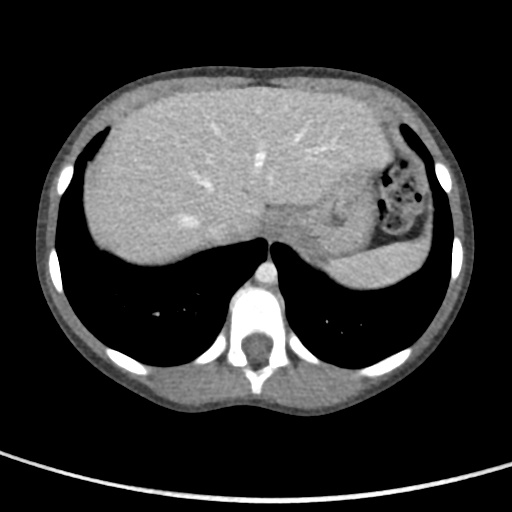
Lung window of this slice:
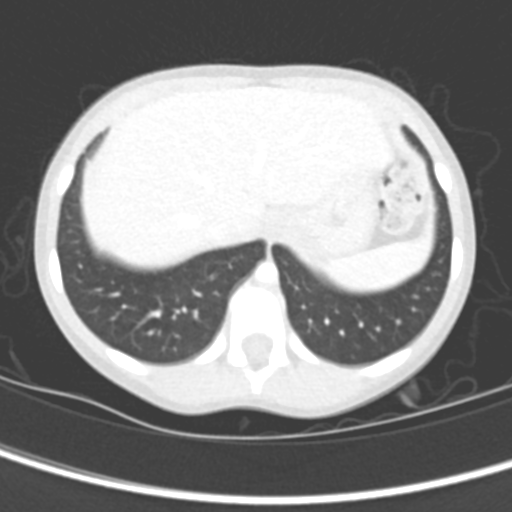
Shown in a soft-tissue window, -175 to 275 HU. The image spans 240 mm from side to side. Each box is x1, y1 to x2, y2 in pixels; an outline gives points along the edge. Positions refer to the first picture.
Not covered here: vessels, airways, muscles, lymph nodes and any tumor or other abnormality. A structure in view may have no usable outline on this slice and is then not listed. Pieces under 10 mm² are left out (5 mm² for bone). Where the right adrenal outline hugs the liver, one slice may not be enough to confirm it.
Axial CT image, 5 y, girl, with contrast.
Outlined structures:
Right lung at outline [101, 133, 104, 133, 101, 142, 85, 160, 79, 198, 85, 231, 98, 252, 134, 268, 153, 270, 179, 264, 215, 248, 253, 240, 265, 243, 265, 257, 230, 295, 223, 322, 213, 340, 200, 353, 181, 363, 147, 363, 111, 347, 84, 324, 64, 290, 56, 250, 60, 203, 74, 177, 77, 160]. Liver: outline [240, 87, 332, 92, 360, 98, 376, 112, 392, 157, 372, 174, 363, 171, 350, 173, 313, 202, 271, 203, 263, 212, 259, 231, 248, 239, 198, 249, 158, 264, 129, 262, 103, 249, 86, 215, 84, 182, 88, 165, 101, 151, 113, 126, 164, 96]. Spinal canal at x1=243 y1=334 x2=271 y2=362. Esophagus: x1=261 y1=217 x2=284 y2=238. The left lung is at outline [403, 127, 408, 128, 425, 147, 431, 157, 435, 179, 447, 198, 452, 236, 447, 286, 433, 316, 408, 345, 368, 365, 339, 365, 313, 353, 292, 328, 271, 248, 274, 244, 286, 246, 307, 267, 349, 292, 386, 290, 419, 272, 428, 261, 434, 244, 436, 205, 426, 162, 406, 140]. Stomach at outline [355, 174, 365, 177, 373, 190, 374, 217, 367, 242, 353, 251, 323, 256, 313, 253, 293, 239, 284, 215, 317, 203]. Spleen at outline [425, 236, 429, 237, 429, 247, 422, 263, 411, 273, 382, 286, 361, 288, 348, 285, 331, 275, 324, 265, 335, 258, 393, 243, 416, 240]. Large intestine at outline [400, 152, 417, 164, 425, 183, 427, 201, 425, 211, 414, 221, 407, 233, 392, 235, 376, 226, 375, 180]. Bones: x1=49 y1=251 x2=61 y2=291; x1=57 y1=166 x2=72 y2=193; x1=106 y1=349 x2=146 y2=374; x1=196 y1=335 x2=225 y2=363; outline [247, 288, 265, 290, 277, 300, 285, 338, 284, 351, 287, 363, 276, 367, 271, 372, 261, 384, 259, 392, 252, 390, 245, 370, 259, 375, 269, 365, 269, 357, 273, 348, 272, 337, 263, 331, 252, 331, 242, 338, 240, 344, 246, 363, 243, 366, 236, 366, 228, 359, 233, 300, 241, 290]; x1=290 y1=335 x2=317 y2=363; outline [404, 350, 409, 350, 408, 356, 399, 365, 389, 371, 378, 375, 367, 375, 361, 373, 364, 369, 378, 364]; x1=436 y1=164 x2=451 y2=191; x1=452 y1=238 x2=462 y2=278. Skin surface at outline [195, 66, 318, 66, 366, 74, 391, 84, 413, 100, 446, 143, 463, 177, 469, 201, 473, 232, 471, 272, 463, 299, 440, 342, 415, 370, 391, 387, 356, 405, 323, 415, 291, 415, 255, 407, 177, 411, 154, 403, 108, 377, 77, 349, 62, 329, 44, 294, 36, 259, 40, 199, 54, 159, 80, 120, 112, 91, 150, 74].